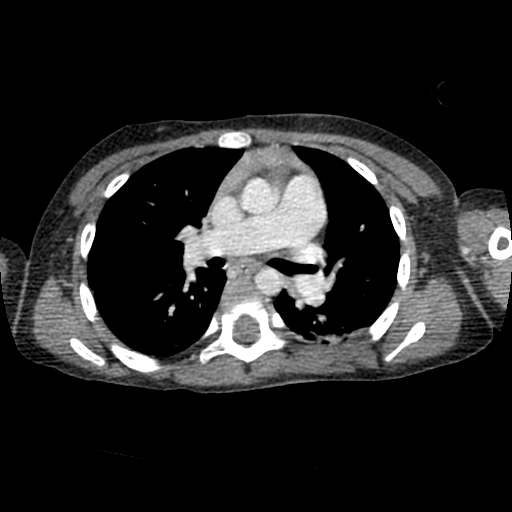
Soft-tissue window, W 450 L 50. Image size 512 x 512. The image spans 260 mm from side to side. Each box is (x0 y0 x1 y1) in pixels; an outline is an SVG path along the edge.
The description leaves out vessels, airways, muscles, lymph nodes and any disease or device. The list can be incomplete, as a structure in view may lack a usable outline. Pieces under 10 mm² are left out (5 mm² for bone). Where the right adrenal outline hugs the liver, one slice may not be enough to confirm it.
Transverse CT slice, girl aged 5, contrast-enhanced.
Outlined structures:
[{"structure": "right lung", "location": ["outline M187 148H221L240 152L219 182L199 223H186L173 236L183 247L181 269L185 276L180 290L183 294L198 284V269L209 268L213 258L222 260L220 269L225 280L203 332L183 347L174 343L172 353L158 355L132 347L111 329L96 302V291L90 286L88 260L96 237V226L107 202L142 168Z with a hole M172 302L176 303L174 317L160 328Z"], "area": "about 49.7 cm² on this slice"},
{"structure": "thymus", "location": ["outline M274 145H280L288 149L311 171L307 172L282 165H268L254 171L229 191L221 195L217 194L231 170L246 153L257 148Z"], "area": "about 4.4 cm² on this slice"},
{"structure": "spinal canal", "location": ["outline M243 317L252 318L258 326V336L256 339L252 341H240L234 336L235 324L240 318Z"]},
{"structure": "esophagus", "location": ["(236 263 251 274)"]},
{"structure": "left lung", "location": ["outline M298 147L319 150L344 162L373 187L387 209L398 245L395 286L379 314L366 325L336 333L313 329L295 331L274 304L284 292L299 312L310 309L314 316L313 325L323 326L329 318L320 308L338 281V273L347 258L344 254L329 265L330 254L325 247L330 222L326 190L311 165L297 153Z"], "area": "about 28.3 cm² on this slice"},
{"structure": "skeleton", "location": ["(70 338 103 365)", "outline M82 284L89 290L92 296L96 310L93 317L96 319H88L84 312L79 293L80 286Z", "(80 225 95 256)", "(104 174 127 196)", "outline M115 345L147 357L157 367L156 369L146 372L129 367L114 353L112 348Z", "outline M252 302L259 304V308L267 313V324L274 335L283 342L281 347L265 351L250 361L240 359L229 353H219L202 362L200 359L202 352L214 343L222 333V316L225 313H230L240 304Z with a hole M242 313H248L254 317L259 323L261 331V337L248 348L238 345L231 338L232 324Z", "(206 318 217 334)", "outline M232 132L247 134L249 137V142L246 145L239 147L220 145L219 139L224 134Z", "(272 313 282 326)", "(348 158 376 183)", "outline M394 303L397 304V310L394 318L386 330L377 339H374V335L371 332L370 328L386 309Z", "outline M418 322H422L425 327L423 334L417 340L404 346L393 357L387 360L386 357L399 346L412 327Z", "(390 207 405 239)", "(397 254 410 288)", "outline M498 227H504L509 231L510 235V255L502 260L493 257L488 249V242L494 230Z"]},
{"structure": "outer skin contour", "location": ["outline M292 112L334 114L378 126L418 148L457 186L493 190L505 201L510 208V304L495 333L482 349L460 361L396 379L315 381L231 393L146 389L82 379L37 363L20 350L1 302V240L22 243L32 236L66 175L95 144L125 126L142 122L218 120L250 114Z"]}]